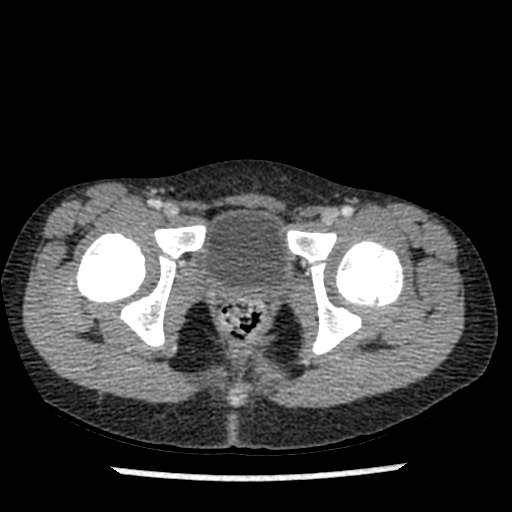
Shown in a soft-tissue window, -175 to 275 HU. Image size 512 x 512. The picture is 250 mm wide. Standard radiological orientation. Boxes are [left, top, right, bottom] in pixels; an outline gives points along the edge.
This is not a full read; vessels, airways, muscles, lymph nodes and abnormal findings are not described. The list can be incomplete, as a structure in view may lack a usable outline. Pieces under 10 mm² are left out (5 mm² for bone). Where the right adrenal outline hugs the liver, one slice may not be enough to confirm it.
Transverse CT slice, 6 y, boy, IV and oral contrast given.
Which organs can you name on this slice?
Right proximal femur, urinary bladder, rectum and left proximal femur.
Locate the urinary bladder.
Outline 237,212 265,214 284,227 288,270 285,280 277,287 257,291 228,286 209,275 206,255 209,231 219,219; 13.3 cm².
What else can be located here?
- Right proximal femur: outline 109,234 120,234 134,242 142,254 144,270 141,281 130,293 110,300 96,301 79,289 78,272 82,260 92,244 102,236; 8.4 cm²
- Rectum: outline 234,294 255,294 267,308 271,319 271,329 266,341 255,351 246,354 236,354 222,348 215,340 211,330 211,317 216,305 223,298; 7.1 cm²
- Left proximal femur: outline 359,244 385,246 397,257 401,270 401,282 395,297 387,303 375,306 356,304 343,294 338,285 338,272 344,257; 7.8 cm²
- Other bones: outline 160,256 166,257 175,263 175,273 163,315 162,327 164,341 161,345 150,346 120,318 120,315 123,307 148,296 155,289 161,274; [154, 225, 205, 258]; outline 290,230 335,234 335,242 326,258 314,263 316,265 325,264 323,286 328,301 337,308 341,307 355,314 361,320 357,330 321,354 312,350 319,329 318,306 311,272 314,264 303,256 292,252 289,248 287,236
- Skin surface: outline 238,159 280,162 340,184 390,194 436,212 458,226 483,262 496,307 495,343 481,373 471,383 429,409 392,427 305,449 188,449 145,443 88,425 53,406 40,392 24,363 1,300 1,266 30,215 47,198 75,184 109,178 163,176